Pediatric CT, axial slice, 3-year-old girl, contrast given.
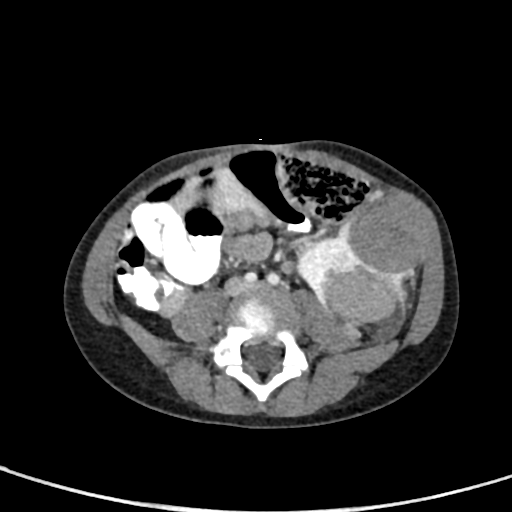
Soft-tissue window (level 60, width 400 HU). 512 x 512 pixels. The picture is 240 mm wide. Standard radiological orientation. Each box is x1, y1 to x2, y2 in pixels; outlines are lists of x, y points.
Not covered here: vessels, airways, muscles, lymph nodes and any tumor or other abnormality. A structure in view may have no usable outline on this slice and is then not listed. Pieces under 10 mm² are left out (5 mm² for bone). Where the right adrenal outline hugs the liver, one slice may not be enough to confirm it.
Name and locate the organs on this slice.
- Large intestine: outline [129, 222, 147, 250, 147, 263, 170, 276, 181, 287, 176, 295, 156, 311, 146, 311, 134, 305, 126, 297, 116, 279, 114, 262, 118, 238]; outline [248, 149, 274, 150, 354, 174, 369, 182, 369, 197, 337, 226, 333, 235, 325, 236, 327, 231, 323, 228, 290, 238, 278, 230, 269, 208, 244, 187, 230, 169, 233, 156]; 24.4 cm²
- Small intestine: outline [215, 164, 225, 165, 239, 185, 267, 208, 272, 222, 262, 229, 273, 237, 273, 246, 263, 260, 244, 259, 222, 251, 215, 274, 195, 285, 184, 306, 165, 318, 160, 315, 161, 311, 183, 290, 183, 286, 149, 254, 132, 222, 131, 212, 138, 201, 158, 184]; 26.1 cm²
- Left kidney: outline [392, 194, 406, 200, 419, 212, 425, 223, 428, 246, 413, 275, 404, 283, 407, 300, 401, 327, 392, 341, 381, 343, 357, 325, 330, 315, 313, 289, 298, 274, 296, 264, 310, 245, 322, 238, 334, 237, 338, 228, 365, 205]; 26.7 cm²
- Bones: outline [249, 303, 260, 307, 265, 314, 268, 314, 269, 316, 265, 319, 268, 327, 265, 332, 255, 333, 240, 344, 242, 371, 260, 385, 265, 385, 281, 372, 286, 353, 285, 344, 278, 338, 278, 333, 282, 331, 288, 332, 293, 337, 307, 363, 306, 368, 299, 375, 291, 377, 275, 387, 262, 401, 237, 378, 229, 375, 225, 366, 218, 365, 214, 360, 213, 349, 227, 335, 228, 329, 232, 326, 244, 327, 246, 325, 240, 312]
- Skin surface: outline [304, 140, 339, 142, 380, 158, 416, 182, 441, 211, 455, 254, 459, 311, 453, 339, 439, 366, 412, 391, 384, 407, 343, 421, 289, 429, 250, 429, 190, 421, 141, 405, 111, 387, 80, 352, 64, 311, 64, 282, 68, 266, 78, 243, 98, 213, 133, 178, 175, 154, 234, 144, 270, 145]